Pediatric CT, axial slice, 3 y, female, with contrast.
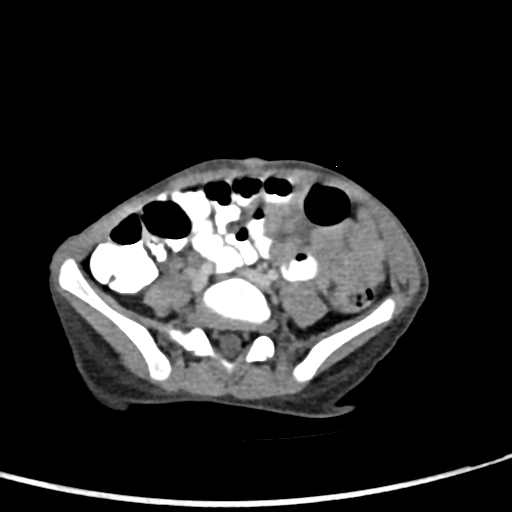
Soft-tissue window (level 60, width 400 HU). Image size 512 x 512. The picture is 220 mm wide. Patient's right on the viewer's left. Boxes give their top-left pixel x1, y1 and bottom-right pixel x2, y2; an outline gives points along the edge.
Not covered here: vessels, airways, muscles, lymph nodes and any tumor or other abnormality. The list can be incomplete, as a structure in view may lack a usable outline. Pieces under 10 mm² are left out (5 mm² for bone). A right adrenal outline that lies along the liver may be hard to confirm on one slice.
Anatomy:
Small bowel: outline [268, 174, 324, 182, 345, 190, 352, 204, 362, 206, 375, 223, 384, 245, 384, 280, 377, 286, 366, 281, 336, 284, 331, 280, 323, 290, 304, 281, 284, 279, 277, 264, 268, 259, 223, 274, 216, 273, 208, 260, 172, 273, 160, 270, 150, 251, 150, 244, 161, 244, 171, 254, 176, 254, 192, 233, 192, 220, 175, 198, 157, 196, 173, 188, 216, 178]; area 34.6 cm²
Large bowel: outline [166, 199, 175, 200, 189, 217, 191, 229, 183, 246, 172, 252, 163, 243, 151, 242, 147, 248, 156, 265, 157, 275, 136, 293, 118, 293, 100, 283, 89, 265, 96, 246, 126, 215, 148, 202]; x1=330 y1=283 x2=375 y2=313; area 12.7 cm²
Bone: outline [68, 259, 74, 261, 82, 277, 103, 302, 119, 314, 146, 329, 156, 347, 169, 363, 170, 371, 164, 379, 156, 379, 150, 375, 148, 364, 140, 350, 111, 319, 60, 285, 60, 270]; outline [195, 328, 199, 328, 205, 334, 212, 349, 213, 355, 198, 355, 193, 350, 186, 349, 170, 334, 170, 330, 175, 330, 179, 331, 182, 334, 187, 334]; x1=204 y1=278 x2=269 y2=323; x1=246 y1=336 x2=273 y2=361; outline [388, 299, 393, 301, 394, 307, 391, 316, 387, 320, 360, 332, 336, 348, 318, 366, 310, 378, 299, 381, 295, 377, 295, 368, 307, 357, 316, 344, 323, 339, 361, 321]
Body surface (skin): outline [217, 159, 302, 161, 325, 168, 381, 201, 405, 227, 422, 257, 427, 273, 427, 290, 419, 311, 394, 347, 333, 415, 309, 419, 199, 402, 119, 406, 92, 393, 76, 369, 49, 287, 50, 263, 58, 247, 72, 235, 172, 174]